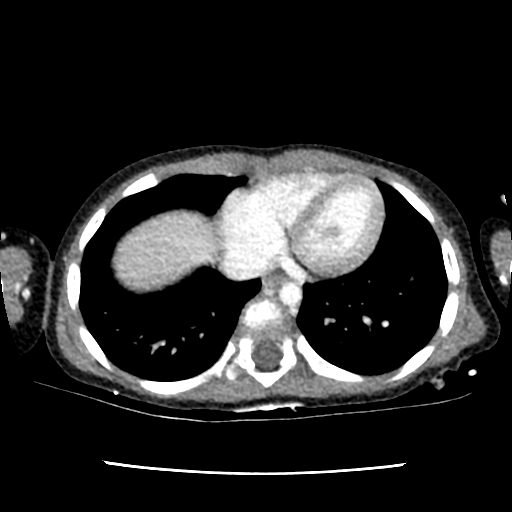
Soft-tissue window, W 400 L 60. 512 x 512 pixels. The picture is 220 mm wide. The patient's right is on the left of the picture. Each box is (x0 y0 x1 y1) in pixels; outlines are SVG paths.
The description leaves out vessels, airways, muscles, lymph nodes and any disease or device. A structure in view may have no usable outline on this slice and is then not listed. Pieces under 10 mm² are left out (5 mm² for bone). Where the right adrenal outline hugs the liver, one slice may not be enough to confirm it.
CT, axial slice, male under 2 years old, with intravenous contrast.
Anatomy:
[{"structure": "right lung", "location": ["outline M178 174L243 176L245 181L231 190L211 213L187 208L170 209L151 215L127 230L117 240L111 255L110 267L116 281L130 292L147 294L176 284L201 267H209L230 280L258 279L261 284L257 293L244 304L225 347L208 368L184 379L156 381L118 367L89 331L79 305L80 271L88 242L119 201Z"]},
{"structure": "liver", "location": ["outline M176 208L201 212L214 221L221 235L218 259L197 267L184 278L157 291H128L116 281L110 268L119 239L146 218Z"]},
{"structure": "heart", "location": ["outline M305 170L356 173L374 183L383 204V219L371 251L354 268L330 277L297 278L275 263L264 272L248 278L229 277L221 266L224 246L222 206L226 198L236 188L262 178Z"]},
{"structure": "vertebral canal", "location": ["outline M267 339L272 340L278 345L281 351V358L278 365L273 369H260L252 358V351L254 346L258 342Z"]},
{"structure": "esophagus", "location": ["(264 266 290 291)"]},
{"structure": "left lung", "location": ["outline M380 182L396 190L430 224L441 249L447 292L439 323L429 341L398 367L370 375L344 369L324 359L310 345L296 319L305 284L347 274L373 252L385 219L384 201L378 186Z"]},
{"structure": "bone", "location": ["(67 263 79 309)", "(79 208 104 249)", "outline M81 327L84 328L94 339L102 351L109 365V368L100 363L88 351L80 337L79 329Z", "(123 173 157 195)", "outline M230 342L233 344L235 350L225 362V365L220 375H217L215 373L208 375L204 381L194 387L175 394H159L146 389L140 383L141 381L177 382L195 378L207 372L221 359Z", "(226 365 235 379)", "outline M248 337L252 341L250 356L254 363L253 369L256 372H276L281 368L280 361L283 357L282 346L286 338H288L292 343L291 347L296 358V362L271 385L266 387L264 386L245 368L241 367L234 361L240 352V340L242 338Z", "outline M265 300L275 305V307L279 310V316L273 320L269 319L263 325H258L256 327H251L247 325L244 320L246 311L251 305L257 304Z", "outline M300 336L304 338L309 346L323 360L338 368L359 376L362 379L360 381L348 382L336 380L333 378L320 375L315 372L306 358L297 348V341Z", "outline M393 182L401 184L415 194L428 208L433 216V221H430L418 211L393 185Z", "outline M428 346H433L432 352L419 366L403 377L393 379L414 355Z", "(440 292 458 335)", "(442 239 460 284)"]},
{"structure": "body surface (skin)", "location": ["outline M300 142L339 146L400 164L428 178L471 224L494 220L510 224V295L499 307L495 337L484 351L440 383L387 401L306 409L292 401L277 400L247 405L231 413H218L166 409L96 389L72 378L43 349L26 345L16 338L1 308L4 304L0 283L1 230L15 228L52 242L63 234L86 199L105 180L149 156L212 144L272 147Z"]}]